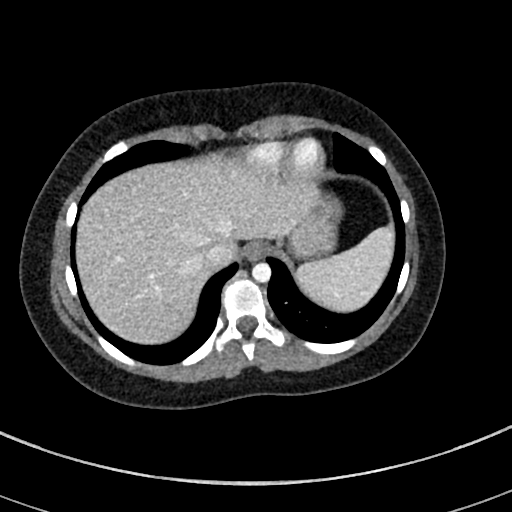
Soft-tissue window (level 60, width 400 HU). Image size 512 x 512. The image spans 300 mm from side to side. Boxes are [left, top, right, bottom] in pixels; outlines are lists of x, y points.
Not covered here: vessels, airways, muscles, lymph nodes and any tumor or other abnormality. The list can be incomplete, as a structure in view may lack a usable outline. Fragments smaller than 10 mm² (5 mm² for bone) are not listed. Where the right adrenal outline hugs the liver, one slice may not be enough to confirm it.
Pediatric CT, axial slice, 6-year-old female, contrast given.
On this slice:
Spinal canal: [237, 315, 257, 333]
Right lung: outline 157,141 179,144 185,148 185,152 170,159 148,161 146,163 124,169 119,173 108,177 86,197 84,196 93,178 107,162 139,144; outline 232,265 235,265 236,268 221,286 219,310 208,337 188,355 171,363 143,361 119,349 95,327 84,304 86,303 95,319 107,331 123,341 137,346 165,346 184,335 194,323 198,314 200,297 209,280
Left lung: outline 336,134 363,149 385,171 399,203 403,224 403,262 395,290 377,318 352,337 326,343 305,339 280,320 268,299 272,277 269,259 283,264 299,293 312,304 332,314 348,315 365,308 383,286 394,261 397,239 394,212 381,187 362,173 336,168
Heart: outline 303,137 316,138 326,156 323,174 314,183 290,183 266,179 250,172 233,157 235,149 239,146 266,140
Esophagus: [242, 239, 266, 261]
Liver: outline 209,154 228,156 245,171 263,180 315,185 322,197 283,237 239,238 236,255 211,271 201,282 191,320 176,337 163,343 126,340 97,317 82,288 76,262 76,235 82,209 101,186 120,174 145,165
Spleen: outline 388,222 393,230 389,267 377,290 362,307 350,312 334,311 314,302 303,293 295,274 298,266 347,250
Stomach: outline 325,190 334,192 344,209 344,217 338,227 336,247 332,252 316,259 297,261 288,254 286,242 298,224 324,199 323,193
Skeleton: [65, 267, 76, 294]; [66, 203, 76, 225]; outline 99,338 102,338 116,348 129,358 133,362 133,364 125,363 110,355 102,347; [104, 142, 126, 160]; outline 219,318 222,322 222,325 215,334 210,351 196,362 185,365 183,362 199,349 214,332; outline 238,280 249,280 259,289 265,308 264,317 275,330 281,332 283,335 284,341 281,345 276,345 265,337 256,337 254,332 258,326 257,318 254,315 244,314 240,316 235,323 235,328 241,336 239,338 229,339 221,345 222,348 220,350 217,349 216,341 227,329 229,324 224,304 225,291 228,286; [242, 343, 254, 359]; outline 349,340 352,340 354,342 349,348 333,354 320,353 314,351 306,345 307,342 316,344 336,344; [369, 147, 385, 164]; [398, 263, 408, 291]; [401, 201, 409, 221]
Outer skin contour: outline 282,81 320,84 356,99 392,129 426,175 441,213 445,265 439,297 422,336 400,362 382,374 355,385 320,393 256,395 193,409 149,409 118,403 91,391 73,378 47,349 29,318 20,290 22,239 32,207 48,176 68,147 90,124 122,104 173,90